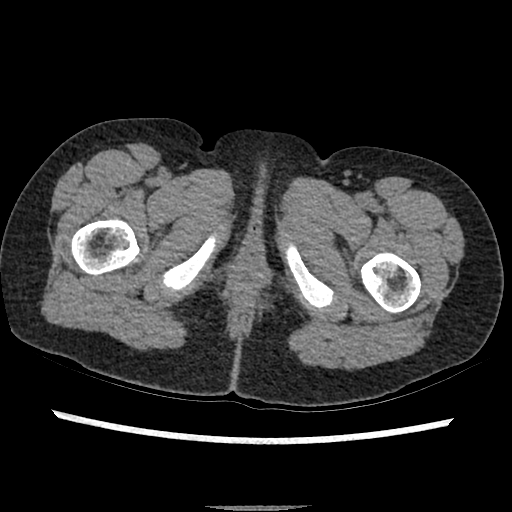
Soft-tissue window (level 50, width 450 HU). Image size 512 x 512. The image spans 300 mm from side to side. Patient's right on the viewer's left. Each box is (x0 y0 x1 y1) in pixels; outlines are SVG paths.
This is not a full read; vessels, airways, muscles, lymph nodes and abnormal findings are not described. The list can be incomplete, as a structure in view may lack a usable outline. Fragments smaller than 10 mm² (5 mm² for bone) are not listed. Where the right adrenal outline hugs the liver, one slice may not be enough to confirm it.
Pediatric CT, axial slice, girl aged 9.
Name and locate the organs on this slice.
| Structure | Location |
|---|---|
| Rectum | (233 281 254 311) |
| Right proximal femur | outline M106 220H117L128 225L135 238L138 252L125 265L92 274L85 271L77 263L72 250V240L81 228Z |
| Left proximal femur | outline M381 253L397 256L406 262L419 278L420 286L417 296L409 306L399 311H390L384 308L369 291L361 277L362 266Z |
| Other bones | outline M210 237H213L215 240L213 243V249L204 262V264L190 282L179 289H174L170 286H167L163 281L164 274L175 266L188 260Z; outline M290 246H293L296 249L309 273L333 292L332 299L327 305L317 307L311 304L304 297L288 263L287 251Z |
| Outer skin contour | outline M124 118H167L182 122L205 141L202 148L206 151L213 150L217 140L230 132L260 129L297 136L312 146L322 160L346 148L368 146L413 154L444 166L475 194L487 214L499 248L503 290L497 317L487 339L464 363L399 391L367 401L326 407H295L230 395L204 397L157 391L95 373L28 345L14 332L1 298V231L28 181L62 143L85 128Z |